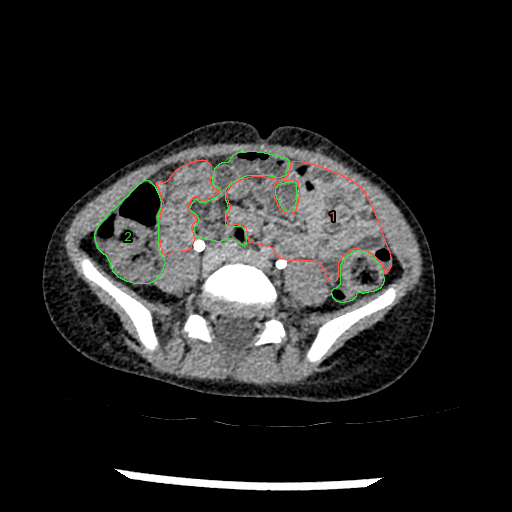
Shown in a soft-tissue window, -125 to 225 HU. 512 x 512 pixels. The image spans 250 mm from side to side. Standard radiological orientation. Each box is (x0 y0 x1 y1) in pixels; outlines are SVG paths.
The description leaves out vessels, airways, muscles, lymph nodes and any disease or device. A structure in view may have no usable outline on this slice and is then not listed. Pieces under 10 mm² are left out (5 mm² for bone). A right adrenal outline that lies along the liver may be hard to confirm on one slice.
Pediatric CT, axial slice, 4 y, male, with intravenous contrast.
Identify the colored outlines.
1: small intestine
2: large intestine
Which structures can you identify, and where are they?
Small intestine: outline M202 159L211 165L210 182L218 193L204 200L195 196L190 201L187 209L196 218L191 227L194 241L188 250L174 251L165 256L159 240V217L163 202L156 182H164L179 167Z; outline M292 161L321 166L362 188L390 252L391 266L386 273L371 253L354 248L339 260L338 277L330 281L318 263L280 258L271 247L250 242L242 224L227 223L226 214L230 206L226 193L233 183L252 176L284 178Z with a hole M291 179L298 183L299 195L296 209L287 213L277 204L273 188L277 182Z. Large intestine at outline M143 180H149L155 186L161 200L158 213V246L165 263L154 281L133 283L118 277L112 271L107 257L96 246L94 233L105 216Z; outline M244 151L264 152L287 158L289 162L286 174L281 177L247 175L232 182L226 188L225 199L228 209L225 213V223L228 227L239 225L243 227L246 235L244 246L229 238L215 241L196 236L194 226L198 218L189 209L191 203L196 198L200 202H205L218 195L221 192L212 183L214 168L221 162H227L233 154Z; (275 181 296 211); (331 250 384 302). Bones at outline M84 260H88L109 282L139 302L149 312L153 333L157 343L152 349L148 348L142 342L133 321L115 298L84 274L82 268V262Z; (184 315 210 341); (205 264 275 303); outline M272 319L277 320L282 325L284 335L278 342H267L257 345L256 342L266 328V323Z; outline M390 288H392L395 293L391 303L361 317L344 330L319 359L314 361L310 360L308 353L320 329L326 323L364 306L382 295Z. Skin surface at outline M226 121L240 122L263 131L297 127L325 137L383 179L416 218L427 241L433 265V322L417 359L387 387L339 402L204 393L97 363L73 348L55 327L43 295V266L52 234L69 208L98 183L140 157L196 128Z.